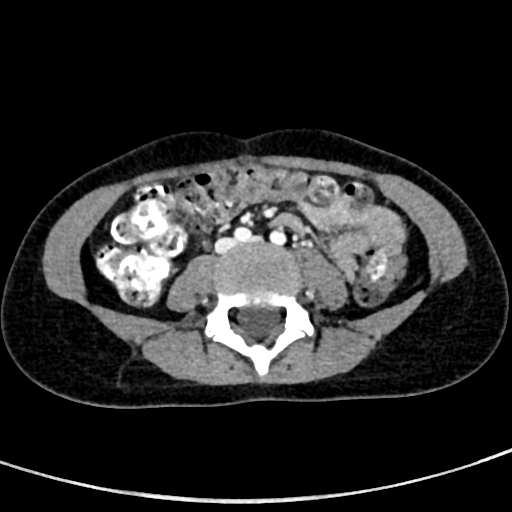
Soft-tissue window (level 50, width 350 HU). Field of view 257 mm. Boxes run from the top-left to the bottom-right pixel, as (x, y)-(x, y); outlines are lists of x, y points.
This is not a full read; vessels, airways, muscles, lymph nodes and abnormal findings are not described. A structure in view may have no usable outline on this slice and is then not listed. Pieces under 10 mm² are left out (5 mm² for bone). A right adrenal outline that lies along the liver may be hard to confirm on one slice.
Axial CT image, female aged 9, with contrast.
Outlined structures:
Small intestine: outline (281, 212) (290, 212) (298, 216) (301, 219) (303, 225) (303, 233) (300, 235) (285, 225) (269, 227) (267, 224); outline (342, 196) (350, 200) (350, 205) (355, 210) (361, 210) (368, 204) (393, 210) (401, 217) (406, 232) (405, 247) (393, 255) (389, 256) (377, 245) (369, 246) (363, 253) (356, 253) (354, 255) (357, 272) (353, 284) (347, 281) (335, 264) (316, 228) (296, 207) (302, 200) (324, 208)
Large intestine: outline (244, 163) (324, 174) (338, 184) (357, 181) (372, 189) (374, 201) (360, 209) (355, 209) (345, 194) (326, 206) (302, 199) (296, 203) (289, 200) (253, 203) (207, 235) (187, 240) (183, 251) (172, 262) (169, 276) (161, 283) (159, 298) (153, 305) (134, 307) (122, 301) (114, 284) (96, 268) (94, 254) (98, 248) (112, 241) (111, 224) (118, 214) (131, 207) (135, 190) (151, 180) (174, 184) (193, 174); (353, 246)-(407, 307)
Bones: outline (219, 294) (227, 296) (244, 294) (246, 296) (246, 303) (232, 306) (227, 310) (227, 319) (229, 328) (248, 347) (261, 345) (270, 351) (286, 328) (287, 309) (283, 305) (274, 305) (268, 301) (271, 294) (293, 297) (296, 303) (307, 313) (313, 332) (309, 335) (305, 331) (302, 337) (290, 342) (279, 351) (270, 359) (268, 370) (261, 375) (248, 355) (220, 341) (215, 341) (212, 336) (206, 334) (208, 316) (218, 305)
Skin surface: outline (291, 126) (329, 130) (401, 156) (445, 183) (472, 210) (487, 233) (510, 282) (510, 323) (494, 352) (480, 368) (448, 387) (405, 397) (254, 401) (210, 407) (134, 409) (71, 401) (37, 385) (19, 369) (1, 345) (1, 283) (30, 224) (54, 195) (89, 170) (173, 132) (212, 129) (246, 135)